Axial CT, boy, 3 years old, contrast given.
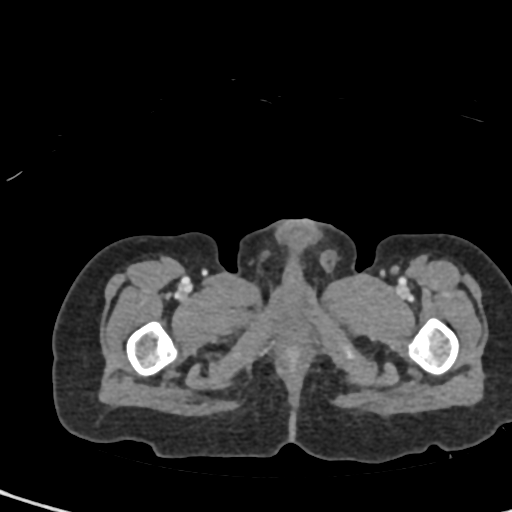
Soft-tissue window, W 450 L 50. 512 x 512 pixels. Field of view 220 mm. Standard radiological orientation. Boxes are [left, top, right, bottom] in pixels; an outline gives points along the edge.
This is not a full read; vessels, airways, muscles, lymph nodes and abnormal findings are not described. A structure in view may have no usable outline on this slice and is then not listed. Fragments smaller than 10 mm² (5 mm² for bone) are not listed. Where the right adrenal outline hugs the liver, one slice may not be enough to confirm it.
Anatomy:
- Right proximal femur: [127, 322, 176, 375]
- Left proximal femur: [408, 318, 458, 374]
- Skin surface: outline 287,219 328,224 345,234 363,253 398,235 452,235 479,248 509,275 510,426 460,450 432,450 382,463 354,463 325,460 292,448 261,457 171,459 135,443 90,441 73,434 63,425 56,412 52,391 54,325 72,283 97,253 114,242 133,236 190,233 205,236 223,252 230,253 254,231